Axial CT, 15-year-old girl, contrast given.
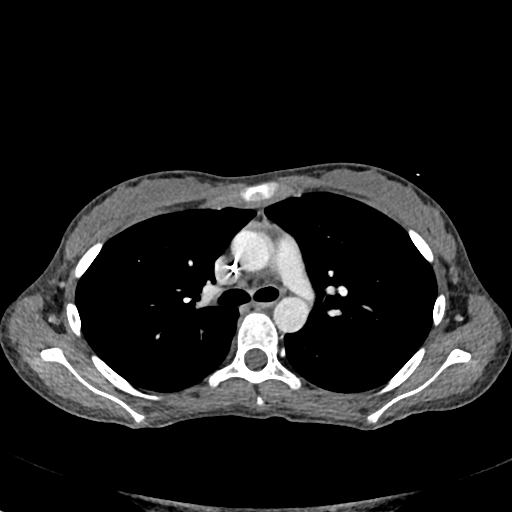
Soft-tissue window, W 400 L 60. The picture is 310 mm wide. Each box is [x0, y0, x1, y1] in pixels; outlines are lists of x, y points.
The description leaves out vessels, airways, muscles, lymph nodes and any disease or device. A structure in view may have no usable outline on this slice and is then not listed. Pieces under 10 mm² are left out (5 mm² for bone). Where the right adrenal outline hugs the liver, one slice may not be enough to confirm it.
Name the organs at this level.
Right breast, right lung, vertebral canal, thymus, esophagus, left lung and left breast.
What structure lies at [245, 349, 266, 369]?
Vertebral canal.
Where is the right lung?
Outline 225,208 251,210 253,216 232,235 214,259 213,279 205,281 199,298 193,304 194,312 220,306 220,297 228,290 242,290 248,296 247,301 235,307 235,332 225,356 202,379 176,391 157,391 131,383 92,348 82,330 76,306 80,279 111,238 136,224 165,214 with a hole 185,295 192,298 189,304 181,300; area 80.5 cm².
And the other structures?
- Right breast: outline 187,177 205,180 211,186 196,193 157,201 122,214 97,231 74,257 67,259 64,256 66,240 75,225 91,208 112,193 143,179; area 12.9 cm²
- Thymus: [248, 215, 281, 233]
- Esophagus: [252, 303, 273, 309]
- Left lung: outline 318,192 356,200 399,225 435,277 437,293 425,338 384,383 363,391 325,389 302,376 286,355 284,337 306,324 318,294 296,238 278,223 278,204 289,198 with a hole 330,284 343,284 348,295 344,298 337,294 328,296 322,302 322,290 with a hole 332,307 338,307 342,314 331,318 325,310; area 80.0 cm²
- Left breast: outline 329,169 374,171 395,178 413,188 426,198 444,218 457,244 456,258 451,261 429,233 399,207 368,191 336,183 323,177 320,172; area 12.4 cm²
- Bone: outline 54,347 59,348 61,350 67,362 85,382 94,388 122,401 136,413 143,416 143,418 139,421 136,421 124,407 117,402 92,391 63,364 56,361 46,361 42,359 40,353 45,349; [66, 304, 80, 334]; outline 96,244 101,245 99,251 86,269 79,276 76,276 75,269 79,261 86,252; outline 94,356 125,380 133,389 148,396 155,396 156,399 134,395 114,385 95,366 92,360; outline 251,313 263,314 273,324 277,336 275,356 279,363 299,381 298,387 293,388 280,379 270,378 261,382 250,382 238,376 231,376 221,380 216,385 210,384 211,376 233,362 238,350 240,328 244,319 with a hole 252,347 262,349 268,357 266,366 260,371 252,371 244,363 244,354; [243, 183, 276, 199]; [256, 398, 263, 406]; [281, 348, 285, 357]; outline 455,349 467,352 470,355 470,358 466,362 456,362 446,366 422,389 411,395 403,397 388,406 375,421 372,421 368,418 370,415 381,409 399,395 414,390 423,385 438,371 450,353; outline 421,349 423,349 424,352 420,362 415,369 400,384 386,391 382,391 405,364; outline 411,230 415,232 427,244 432,253 431,260 427,259 415,245 410,237 409,233; [433, 295, 445, 324]
- Body surface (skin): outline 328,162 368,164 393,172 430,196 454,225 477,277 510,317 511,323 510,362 475,399 452,409 417,413 376,429 237,415 140,429 86,419 61,409 32,389 1,354 1,312 44,271 74,217 112,186 130,178 167,170 242,176